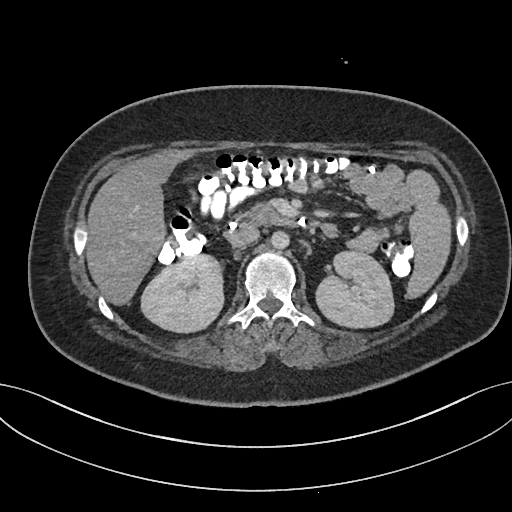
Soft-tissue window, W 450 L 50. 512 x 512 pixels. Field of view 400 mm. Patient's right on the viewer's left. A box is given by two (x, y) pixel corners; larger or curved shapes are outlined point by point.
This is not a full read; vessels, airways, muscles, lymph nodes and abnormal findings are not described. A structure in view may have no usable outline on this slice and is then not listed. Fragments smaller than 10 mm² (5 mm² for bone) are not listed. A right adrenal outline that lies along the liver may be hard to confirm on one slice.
Axial CT, boy aged 15, with contrast.
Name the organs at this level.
Liver, right kidney, large bowel, gallbladder, small bowel, duodenum, pancreas, vertebral canal, left kidney and spleen.
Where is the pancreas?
At (250, 203)-(273, 215); area 1.4 cm².
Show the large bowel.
Outline (180, 205) (189, 207) (193, 215) (192, 224) (185, 233) (185, 237) (189, 240) (196, 231) (199, 231) (205, 236) (206, 241) (200, 252) (189, 253) (169, 264) (164, 264) (160, 262) (158, 256) (171, 232) (169, 223) (170, 219); outline (224, 152) (307, 155) (317, 158) (323, 158) (328, 154) (339, 154) (348, 156) (351, 162) (330, 174) (307, 174) (277, 186) (267, 185) (260, 188) (249, 184) (235, 184) (229, 187) (228, 192) (221, 186) (211, 193) (201, 193) (197, 188) (198, 182) (206, 171) (215, 169) (214, 158); (380, 236)-(413, 277); area 39.5 cm².
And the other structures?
- Liver: outline (165, 151) (190, 151) (192, 154) (179, 162) (160, 185) (165, 235) (157, 255) (130, 299) (124, 305) (115, 305) (99, 289) (88, 267) (90, 207) (103, 185) (117, 172) (143, 157); area 56.1 cm²
- Right kidney: outline (200, 253) (213, 256) (221, 270) (223, 304) (214, 320) (203, 329) (189, 332) (170, 331) (149, 320) (141, 309) (141, 298) (147, 285) (174, 262); area 30.8 cm²
- Gallbladder: (184, 172)-(196, 182)
- Small bowel: outline (233, 186) (250, 186) (256, 189) (263, 189) (270, 186) (273, 187) (260, 193) (246, 197) (231, 212) (225, 212) (218, 220) (213, 219) (209, 213) (203, 216) (200, 212) (199, 202) (197, 201) (194, 203) (189, 192) (191, 188) (194, 188) (199, 196) (208, 196) (218, 189) (222, 188) (227, 194) (231, 192) (231, 187); (288, 175)-(325, 193); outline (313, 220) (326, 223) (333, 223) (336, 227) (337, 236) (333, 238) (328, 237) (318, 226) (314, 227); outline (354, 162) (360, 167) (372, 164) (381, 172) (390, 163) (393, 163) (407, 175) (412, 170) (422, 169) (439, 187) (439, 199) (412, 206) (411, 211) (407, 213) (400, 211) (388, 218) (378, 219) (379, 211) (366, 204) (366, 195) (354, 192) (350, 188) (350, 180) (343, 177) (343, 171); outline (383, 227) (386, 227) (389, 230) (390, 236) (383, 238) (373, 252) (349, 249) (345, 244) (347, 241) (357, 237) (366, 228) (377, 230); (394, 223)-(403, 234); area 38.6 cm²
- Duodenum: outline (248, 211) (258, 216) (266, 216) (274, 212) (289, 218) (295, 218) (299, 215) (306, 215) (311, 219) (312, 225) (309, 228) (287, 228) (276, 225) (263, 224) (258, 227) (244, 228) (229, 237) (225, 237) (222, 234) (223, 225) (226, 222) (234, 220); area 7.2 cm²
- Vertebral canal: (259, 298)-(280, 314)
- Left kidney: outline (342, 251) (368, 254) (383, 268) (389, 280) (394, 303) (393, 313) (387, 322) (375, 327) (352, 328) (333, 322) (319, 309) (315, 297) (316, 290) (325, 278) (338, 275) (333, 261); area 28.4 cm²
- Spleen: outline (433, 203) (440, 203) (449, 217) (451, 229) (449, 253) (441, 272) (431, 287) (419, 297) (411, 299) (407, 294) (414, 269) (414, 246) (409, 227) (410, 218) (419, 206); area 18.7 cm²
- Bone: (74, 230)-(86, 254); (99, 298)-(112, 318); outline (266, 253) (284, 258) (291, 266) (295, 277) (290, 293) (291, 302) (299, 312) (313, 322) (312, 325) (303, 320) (300, 320) (295, 325) (289, 317) (285, 316) (276, 316) (274, 318) (274, 314) (281, 308) (283, 302) (275, 296) (269, 287) (265, 289) (264, 297) (256, 303) (267, 315) (266, 318) (256, 316) (244, 328) (240, 321) (230, 321) (250, 301) (250, 294) (245, 283) (248, 266) (254, 259); (422, 294)-(436, 311); (457, 218)-(467, 244)
- Body surface (skin): outline (238, 84) (319, 86) (384, 94) (423, 106) (460, 130) (486, 161) (510, 219) (510, 294) (491, 331) (467, 349) (389, 385) (342, 399) (294, 407) (211, 407) (172, 401) (100, 377) (59, 352) (36, 321) (28, 289) (28, 253) (34, 220) (44, 188) (58, 160) (84, 131) (124, 106) (178, 90)